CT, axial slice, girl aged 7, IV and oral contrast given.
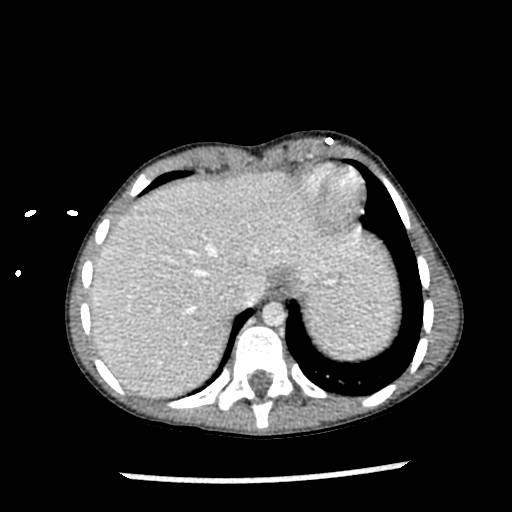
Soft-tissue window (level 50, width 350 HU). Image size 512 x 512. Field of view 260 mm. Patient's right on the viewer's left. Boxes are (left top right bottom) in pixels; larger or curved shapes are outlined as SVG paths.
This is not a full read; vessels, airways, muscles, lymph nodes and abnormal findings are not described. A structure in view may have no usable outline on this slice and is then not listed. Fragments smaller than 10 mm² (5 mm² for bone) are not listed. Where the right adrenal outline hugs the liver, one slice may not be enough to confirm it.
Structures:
- Liver: outline M258 172H275L291 182L315 235L343 243L352 238L349 259L309 279H301L292 273L273 275L260 298L233 316L219 362L209 377L194 389L165 399L132 393L104 363L92 324L94 267L104 243L131 204L165 184L188 178Z; area 91.7 cm²
- Right lung: (147 172 187 190); outline M247 309H250L252 313L235 336L229 355L227 359L222 363V359L228 343L234 319L238 314Z; area 2.0 cm²
- Vertebral canal: (250 371 271 392)
- Esophagus: (267 276 292 300); area 1.3 cm²
- Left lung: outline M293 307H295L297 310L303 334L309 345L316 354L330 366L326 371L322 370L319 367H316L309 371V375L306 374L300 362L290 350L286 339V327L288 324V319L290 317V312Z; outline M357 164L374 176L389 195L405 231L419 277L421 322L417 342L403 370L385 382H372L361 372L360 367L391 350L400 335L404 319L402 281L386 240L365 224L368 183Z; area 15.8 cm²
- Heart: outline M320 163H335L349 167L361 177L364 183L365 197L362 212L354 228L341 239L316 231L312 227L299 194L298 180L301 173Z; area 10.3 cm²
- Spleen: outline M369 237L377 238L392 260L400 292L399 325L390 344L378 354L360 360L334 359L321 352L308 334L300 306V290L311 280L325 288L338 286L342 280V266L352 258L354 245Z; area 22.4 cm²
- Stomach: (320 270 340 287)
- Bone: (80 303 90 333); (81 261 92 287); (95 219 109 243); (95 360 123 393); (130 174 149 195); outline M225 369L229 373V379L218 392L213 402L192 408H175L169 405L172 402L201 392L214 382Z; outline M252 327L268 328L276 334L281 343V358L286 367L291 390L287 394H278L273 397L268 395V390L273 382V374L270 371L257 368L246 375L248 385L254 394L253 397L238 398L227 409H222L219 405V397L234 378L239 337Z; (253 402 271 427); outline M294 364L297 365L302 374L312 384L324 392V397H314L308 395L304 391L303 388L292 376L291 372Z; (363 385 395 406); outline M384 178L393 187L402 201L408 215L409 227H407L402 220L392 196L384 182Z; (411 338 427 371); (418 256 429 287); (423 300 433 332)
- Body surface (skin): outline M302 130H330L361 142L378 157L413 205L445 256L461 296L463 326L453 356L430 382L384 413L323 433L274 439L230 437L157 423L123 411L84 376L72 355L66 335L68 279L93 221L138 168L163 152L205 141L254 144Z